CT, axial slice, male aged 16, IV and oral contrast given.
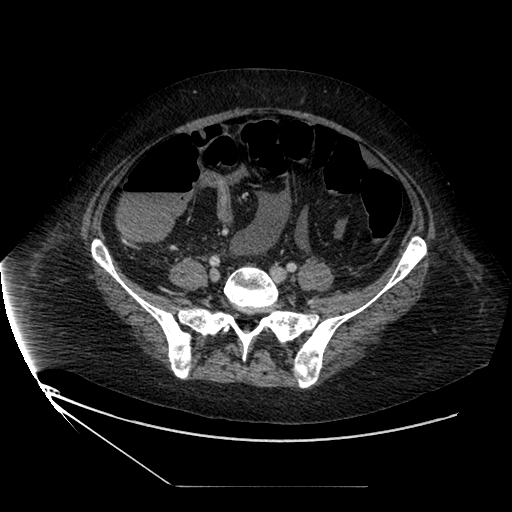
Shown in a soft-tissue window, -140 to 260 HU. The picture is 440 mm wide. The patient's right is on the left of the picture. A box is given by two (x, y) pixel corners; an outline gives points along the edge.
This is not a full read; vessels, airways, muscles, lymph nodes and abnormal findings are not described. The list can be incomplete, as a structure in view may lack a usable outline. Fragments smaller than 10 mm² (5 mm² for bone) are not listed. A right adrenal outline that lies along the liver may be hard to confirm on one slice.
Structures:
Large bowel at outline (177, 132) (190, 135) (198, 149) (201, 173) (183, 212) (162, 240) (154, 243) (129, 241) (120, 234) (115, 223) (120, 186) (150, 148); outline (288, 119) (322, 124) (351, 136) (360, 145) (365, 163) (370, 168) (386, 171) (400, 181) (403, 187) (402, 211) (386, 237) (378, 240) (370, 237) (358, 190) (342, 196) (325, 188) (322, 170) (314, 164) (312, 150) (299, 163) (286, 157) (279, 140) (279, 125). The small bowel is at outline (265, 117) (277, 120) (276, 141) (288, 169) (281, 177) (264, 172) (252, 161) (240, 140) (241, 159) (238, 165) (210, 168) (223, 175) (229, 185) (232, 220) (222, 223) (217, 216) (216, 190) (213, 187) (198, 188) (204, 169) (201, 151) (192, 130) (211, 122) (223, 121) (227, 124) (228, 131) (233, 134) (244, 122). The bone is at outline (101, 236) (103, 238) (103, 245) (109, 254) (119, 278) (144, 301) (154, 307) (169, 312) (179, 328) (189, 334) (189, 364) (191, 367) (185, 377) (177, 376) (172, 369) (168, 356) (168, 341) (158, 321) (93, 257) (92, 242) (95, 238); outline (414, 236) (424, 241) (425, 254) (404, 277) (337, 326) (325, 346) (316, 380) (306, 387) (301, 387) (295, 377) (294, 361) (312, 334) (311, 329) (304, 330) (292, 339) (281, 341) (265, 326) (251, 339) (244, 359) (242, 342) (231, 326) (225, 331) (219, 329) (215, 333) (204, 335) (181, 322) (178, 317) (181, 310) (221, 312) (230, 315) (243, 332) (251, 332) (262, 318) (275, 311) (315, 314) (318, 316) (318, 323) (342, 316) (360, 308) (378, 294) (391, 278); outline (246, 267) (261, 270) (271, 279) (277, 290) (277, 296) (271, 305) (263, 308) (258, 307) (250, 310) (242, 310) (235, 304) (236, 299) (232, 292) (230, 293) (232, 298) (231, 301) (225, 294) (224, 287) (230, 276) (239, 269). Body surface (skin) at outline (228, 68) (287, 68) (342, 80) (382, 102) (421, 138) (510, 281) (499, 333) (489, 359) (481, 368) (447, 387) (425, 393) (397, 407) (346, 421) (303, 427) (204, 419) (125, 397) (65, 371) (50, 371) (39, 376) (32, 372) (16, 342) (2, 301) (0, 259) (40, 219) (92, 147) (124, 113) (175, 82).